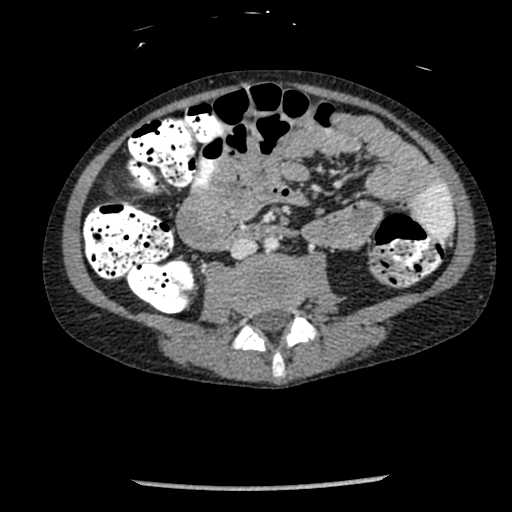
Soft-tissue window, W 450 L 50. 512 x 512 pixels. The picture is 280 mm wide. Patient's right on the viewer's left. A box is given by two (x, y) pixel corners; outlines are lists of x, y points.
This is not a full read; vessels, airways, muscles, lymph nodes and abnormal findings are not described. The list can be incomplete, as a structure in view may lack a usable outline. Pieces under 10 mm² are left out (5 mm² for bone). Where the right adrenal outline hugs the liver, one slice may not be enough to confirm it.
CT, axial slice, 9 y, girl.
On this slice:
Large bowel at outline (105, 202) (129, 204) (168, 224) (173, 247) (157, 263) (182, 260) (195, 279) (188, 294) (188, 303) (182, 310) (175, 313) (163, 311) (144, 300) (131, 288) (125, 273) (108, 279) (94, 270) (86, 254) (83, 229) (90, 212); outline (201, 102) (211, 105) (222, 125) (222, 132) (197, 143) (195, 174) (184, 186) (172, 184) (157, 167) (146, 163) (145, 166) (163, 188) (160, 194) (148, 193) (135, 182) (128, 171) (126, 163) (132, 157) (127, 142) (129, 136) (145, 122) (181, 117) (189, 106); outline (393, 213) (409, 214) (431, 236) (443, 236) (447, 239) (446, 252) (439, 265) (419, 281) (401, 287) (378, 282) (370, 274) (367, 265) (378, 224); area 51.9 cm². Small bowel at outline (266, 81) (300, 90) (312, 102) (330, 102) (343, 113) (371, 114) (413, 145) (446, 184) (454, 212) (452, 232) (449, 235) (432, 234) (410, 211) (395, 208) (371, 195) (365, 181) (380, 160) (363, 144) (357, 151) (334, 154) (316, 151) (311, 157) (295, 159) (306, 167) (309, 179) (295, 181) (284, 178) (283, 181) (293, 191) (300, 191) (308, 205) (266, 204) (254, 217) (234, 227) (214, 251) (185, 243) (176, 227) (177, 211) (188, 196) (196, 176) (200, 148) (225, 130) (213, 101) (222, 93); outline (359, 200) (374, 202) (383, 209) (382, 217) (359, 248) (323, 247) (307, 240) (302, 235) (301, 229) (304, 225) (346, 208); area 76.9 cm². The duodenum is at outline (250, 224) (270, 224) (283, 226) (297, 230) (299, 231) (299, 234) (295, 237) (288, 238) (274, 233) (270, 233) (258, 240) (247, 237) (238, 237) (228, 249) (222, 250) (220, 248) (225, 239) (233, 231); area 2.7 cm². Bone: (234, 326)-(265, 351); (273, 353)-(283, 375); (286, 317)-(315, 346). Body surface (skin) at outline (283, 70) (328, 74) (380, 92) (423, 118) (456, 151) (481, 191) (495, 238) (495, 276) (487, 303) (478, 318) (458, 335) (413, 355) (277, 389) (203, 383) (142, 371) (106, 357) (70, 336) (56, 319) (48, 301) (42, 254) (54, 203) (86, 150) (119, 118) (167, 90) (219, 73).